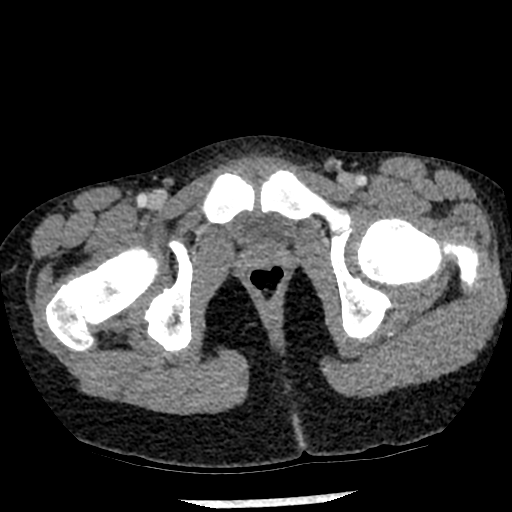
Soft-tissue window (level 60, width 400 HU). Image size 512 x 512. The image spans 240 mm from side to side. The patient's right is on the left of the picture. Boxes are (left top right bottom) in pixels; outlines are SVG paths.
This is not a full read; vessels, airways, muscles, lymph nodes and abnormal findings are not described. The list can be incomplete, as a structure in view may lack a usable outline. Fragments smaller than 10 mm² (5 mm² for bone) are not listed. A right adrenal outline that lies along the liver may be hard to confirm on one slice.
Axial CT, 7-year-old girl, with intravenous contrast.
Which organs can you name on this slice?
Right proximal femur, urinary bladder, rectum and left proximal femur.
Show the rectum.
Outline M271 263L282 264L286 270V278L277 301V323L273 326L266 323L245 276L247 271L251 268Z; 3.6 cm².
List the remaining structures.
Right proximal femur: outline M135 246L143 248L157 262L158 270L154 279L133 301L106 319L99 323L85 322L93 338L89 348L78 351L65 345L52 331L46 318V307L59 288Z; 13.0 cm²
Urinary bladder: outline M252 211H271L285 216L293 226V236L291 240L287 243L260 242L239 247L237 246L233 236L234 223L241 214Z; 4.0 cm²
Left proximal femur: outline M389 218L406 220L435 240L473 248L478 265L472 284L467 286L461 282L460 265L454 253L443 254L436 270L416 281L390 284L369 278L360 266L358 250L369 227L378 220Z; 11.4 cm²
Other bones: outline M172 242H178L184 247L191 264L189 293L191 338L184 347L176 350L166 349L149 334L148 322L145 317L146 311L154 298L171 287L178 277V261L171 247Z; outline M223 174H234L247 183L253 190L254 201L250 209H244L238 212L226 222L217 223L211 221L206 215L204 203L215 181Z; outline M281 170L290 172L330 207L349 217L350 232L343 249L345 266L354 278L381 292L389 300L381 321L365 337L350 336L342 324L340 291L330 259L332 240L337 232L328 220L316 212L295 219L277 211L262 209V186Z
Skin surface: outline M253 135L288 137L342 150L432 156L477 170L497 185L510 210V302L479 378L456 413L435 433L413 443L350 455L302 457L253 467L200 468L157 463L87 443L73 433L49 405L20 353L1 302V237L30 211L60 194L156 168L215 142Z